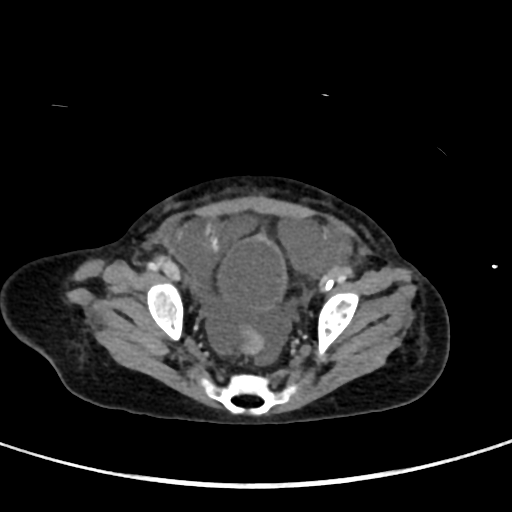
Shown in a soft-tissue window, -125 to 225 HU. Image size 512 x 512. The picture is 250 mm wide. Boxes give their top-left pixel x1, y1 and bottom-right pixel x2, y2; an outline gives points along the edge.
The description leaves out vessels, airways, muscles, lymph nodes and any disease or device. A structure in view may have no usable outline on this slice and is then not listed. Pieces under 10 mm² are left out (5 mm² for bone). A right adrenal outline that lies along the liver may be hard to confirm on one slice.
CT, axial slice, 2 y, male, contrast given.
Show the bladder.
Outline [250, 237, 261, 237, 272, 242, 281, 253, 286, 271, 285, 290, 281, 299, 274, 306, 265, 309, 252, 310, 238, 307, 222, 295, 218, 286, 218, 273, 223, 259, 235, 244]; area 9.7 cm².
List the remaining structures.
- Small bowel: x1=204 y1=222 x2=219 y2=254
- Large bowel: x1=239 y1=323 x2=264 y2=354; area 1.4 cm²
- Bone: x1=148 y1=284 x2=182 y2=338; x1=205 y1=382 x2=213 y2=395; outline [238, 376, 253, 376, 261, 378, 264, 380, 266, 388, 278, 401, 266, 411, 257, 413, 255, 410, 263, 404, 263, 398, 252, 391, 240, 391, 234, 394, 230, 399, 230, 401, 238, 409, 236, 411, 229, 409, 217, 397, 228, 388, 232, 380]; x1=282 y1=390 x2=290 y2=400; x1=318 y1=294 x2=357 y2=351
- Body surface (skin): outline [238, 174, 299, 180, 352, 204, 376, 222, 397, 249, 431, 282, 447, 312, 449, 350, 441, 374, 420, 397, 400, 407, 376, 413, 283, 425, 222, 425, 148, 417, 105, 409, 77, 397, 40, 356, 1, 323, 1, 282, 21, 266, 43, 256, 110, 242, 149, 208, 171, 194, 204, 180]